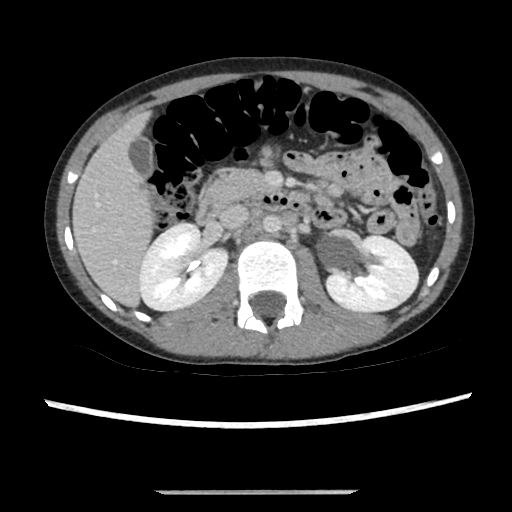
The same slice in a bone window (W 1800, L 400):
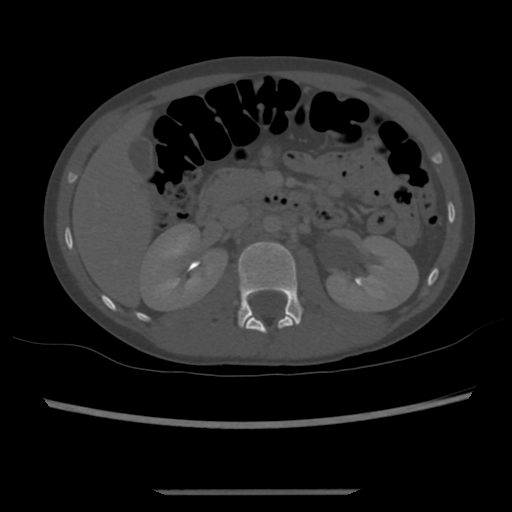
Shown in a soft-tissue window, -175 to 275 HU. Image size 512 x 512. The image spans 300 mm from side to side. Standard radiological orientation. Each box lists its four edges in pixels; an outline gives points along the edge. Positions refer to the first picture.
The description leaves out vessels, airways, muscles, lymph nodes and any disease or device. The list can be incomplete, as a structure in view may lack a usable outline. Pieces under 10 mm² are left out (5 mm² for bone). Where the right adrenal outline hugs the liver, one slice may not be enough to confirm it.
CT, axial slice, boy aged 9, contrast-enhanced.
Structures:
Spinal canal: left=250, top=289, right=285, bottom=317
Liver: outline (142, 112) (151, 113) (143, 130) (127, 141) (125, 156) (145, 192) (153, 225) (137, 270) (139, 304) (130, 308) (103, 291) (87, 272) (75, 241) (72, 202) (80, 176) (95, 151) (121, 126)
Gallbladder: left=127, top=136, right=152, bottom=177
Pancreas: left=224, top=168, right=263, bottom=188
Duodenum: outline (217, 178) (220, 178) (228, 188) (235, 190) (247, 190) (262, 184) (269, 184) (278, 188) (304, 192) (311, 197) (311, 214) (305, 217) (294, 209) (269, 211) (240, 203) (229, 203) (216, 218) (199, 225) (195, 220) (196, 213) (207, 188)
Small intestine: left=232, top=148, right=249, bottom=163; outline (369, 134) (377, 139) (375, 152) (383, 159) (389, 173) (407, 184) (414, 196) (420, 235) (412, 246) (401, 244) (392, 228) (383, 234) (367, 230) (367, 218) (381, 205) (364, 203) (336, 182) (290, 169) (281, 160) (282, 154) (289, 149) (304, 152) (315, 159) (328, 151) (353, 150) (359, 148); left=312, top=205, right=348, bottom=229
Large intestine: outline (258, 74) (273, 74) (296, 81) (307, 104) (314, 91) (330, 89) (360, 98) (378, 112) (398, 121) (425, 153) (439, 207) (440, 225) (430, 228) (424, 224) (412, 188) (390, 172) (376, 151) (380, 142) (373, 133) (366, 134) (358, 144) (340, 147) (327, 135) (314, 133) (307, 125) (294, 125) (278, 137) (263, 134) (249, 146) (234, 147) (227, 157) (207, 165) (197, 187) (191, 218) (176, 221) (157, 231) (152, 204) (142, 182) (154, 170) (150, 129) (155, 117) (174, 98)
Right kidney: outline (181, 222) (192, 223) (198, 228) (199, 246) (203, 250) (223, 247) (228, 255) (227, 263) (213, 287) (195, 302) (170, 311) (153, 309) (141, 298) (140, 266) (158, 236)
Left kidney: outline (370, 235) (385, 236) (400, 245) (414, 261) (419, 280) (411, 295) (396, 307) (374, 312) (358, 312) (346, 309) (334, 301) (326, 289) (325, 281) (329, 275) (337, 272) (350, 280) (369, 274) (368, 261) (359, 243)
Bones: left=64, top=227, right=73, bottom=249; left=68, top=172, right=77, bottom=183; left=101, top=294, right=116, bottom=310; left=135, top=312, right=149, bottom=321; outline (262, 241) (278, 243) (291, 254) (296, 270) (297, 298) (302, 308) (298, 324) (279, 328) (278, 320) (285, 315) (286, 296) (274, 289) (259, 290) (250, 294) (247, 302) (253, 316) (264, 325) (265, 333) (246, 329) (238, 324) (241, 301) (238, 260) (246, 247); left=427, top=268, right=438, bottom=285; left=431, top=152, right=442, bottom=163; left=448, top=202, right=455, bottom=222
Skin surface: outline (243, 56) (315, 58) (375, 72) (409, 92) (450, 140) (471, 190) (474, 218) (471, 252) (450, 297) (412, 333) (385, 347) (318, 365) (189, 365) (156, 357) (121, 340) (90, 317) (63, 287) (48, 253) (44, 208) (54, 167) (76, 131) (105, 102) (139, 82) (190, 64)